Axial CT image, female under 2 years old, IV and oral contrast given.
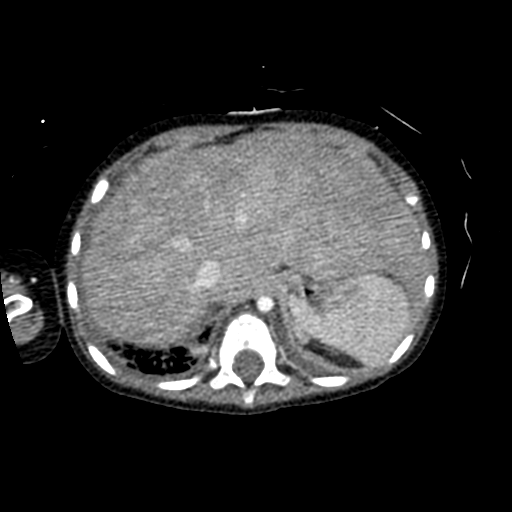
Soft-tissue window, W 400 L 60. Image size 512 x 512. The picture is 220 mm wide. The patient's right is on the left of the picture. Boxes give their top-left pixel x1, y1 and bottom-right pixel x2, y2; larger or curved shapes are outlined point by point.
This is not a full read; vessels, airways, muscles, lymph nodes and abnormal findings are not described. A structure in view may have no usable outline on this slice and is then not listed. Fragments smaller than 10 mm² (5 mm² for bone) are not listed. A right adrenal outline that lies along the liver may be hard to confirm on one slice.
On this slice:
- Liver: outline [252, 130, 338, 136, 355, 144, 379, 166, 419, 228, 424, 285, 421, 309, 412, 327, 413, 305, 405, 286, 396, 276, 381, 270, 322, 280, 314, 280, 304, 272, 296, 271, 285, 283, 248, 287, 222, 302, 209, 303, 186, 335, 163, 347, 126, 343, 107, 334, 92, 321, 82, 290, 84, 250, 102, 206, 126, 171, 143, 158, 162, 150, 230, 142, 237, 135]
- Right lung: outline [126, 343, 161, 348, 182, 346, 191, 357, 192, 363, 188, 369, 180, 373, 169, 375, 153, 375, 144, 373, 136, 368, 123, 353, 122, 346]
- Vertebral canal: outline [245, 348, 256, 350, 262, 356, 263, 359, 263, 368, 261, 372, 253, 379, 244, 379, 240, 377, 235, 373, 232, 367, 235, 354, 239, 350]
- Spleen: outline [367, 273, 377, 273, 397, 283, 405, 292, 410, 307, 403, 335, 389, 357, 376, 367, 367, 366, 309, 335, 296, 323, 287, 302, 288, 296, 293, 293, 312, 308, 335, 308, 356, 293, 359, 286, 356, 277]
- Left adrenal: x1=289 y1=316 x2=310 y2=345
- Stomach: outline [295, 275, 304, 275, 311, 281, 317, 283, 325, 283, 341, 278, 352, 277, 357, 283, 357, 288, 349, 298, 333, 307, 314, 307, 306, 303, 294, 290, 291, 279]
- Bone: x1=4 y1=294 x2=31 y2=319; x1=68 y1=282 x2=77 y2=307; x1=71 y1=233 x2=80 y2=254; x1=89 y1=346 x2=114 y2=373; x1=91 y1=180 x2=107 y2=202; x1=159 y1=378 x2=197 y2=390; outline [244, 314, 249, 314, 259, 319, 267, 328, 275, 349, 275, 368, 279, 373, 289, 378, 285, 384, 265, 381, 256, 385, 255, 381, 265, 364, 257, 351, 245, 347, 234, 355, 231, 365, 232, 371, 241, 380, 243, 386, 231, 382, 218, 388, 211, 386, 211, 381, 222, 368, 220, 364, 220, 349, 228, 326]; x1=313 y1=376 x2=346 y2=386; x1=389 y1=335 x2=412 y2=362; x1=422 y1=232 x2=430 y2=248; x1=425 y1=275 x2=434 y2=296
- Body surface (skin): outline [272, 107, 325, 110, 373, 126, 399, 148, 425, 184, 445, 239, 447, 291, 429, 340, 409, 366, 387, 381, 348, 397, 257, 414, 222, 414, 177, 409, 116, 393, 98, 382, 64, 348, 39, 358, 27, 357, 20, 350, 1, 305, 1, 250, 48, 249, 54, 243, 83, 182, 106, 155, 135, 130, 179, 114]